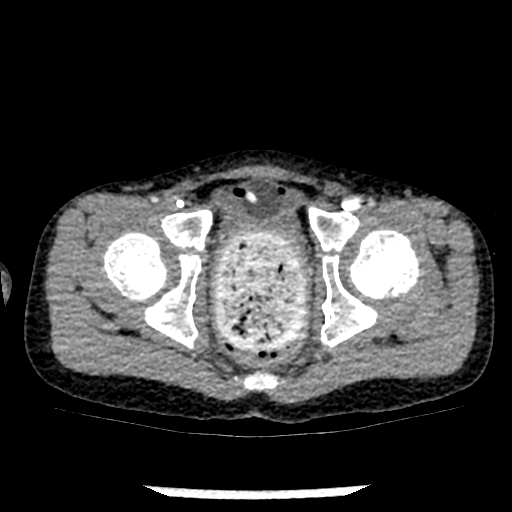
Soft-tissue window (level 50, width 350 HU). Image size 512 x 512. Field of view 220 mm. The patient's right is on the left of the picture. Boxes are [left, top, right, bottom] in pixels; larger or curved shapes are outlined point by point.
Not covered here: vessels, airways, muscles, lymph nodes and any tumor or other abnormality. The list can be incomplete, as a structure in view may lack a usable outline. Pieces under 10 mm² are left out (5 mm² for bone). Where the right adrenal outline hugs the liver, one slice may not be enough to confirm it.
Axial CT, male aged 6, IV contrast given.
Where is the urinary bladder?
Outline 250,180 265,180 286,186 301,192 303,199 289,215 265,224 239,219 213,203 212,193 215,190.
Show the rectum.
Outline 266,225 289,226 301,237 309,270 309,325 303,344 289,361 268,367 247,367 231,360 218,344 211,317 210,277 218,246 229,231 242,226.
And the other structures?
- Right femoral head: outline 129,233 143,234 153,239 158,246 159,260 165,268 165,277 161,287 149,297 130,298 126,296 115,285 106,271 104,259 109,246 118,238
- Left femoral head: outline 377,230 391,230 407,237 417,259 416,281 396,296 378,298 367,295 356,287 350,274 350,266 358,257 361,242 369,233
- Other bones: outline 181,254 196,255 201,261 201,269 195,281 195,299 191,312 197,335 193,340 193,346 190,348 152,327 145,320 146,309 153,306 164,294 179,285 181,279 179,256; [162, 210, 211, 250]; [244, 374, 277, 389]; [308, 207, 359, 251]; outline 336,255 338,256 338,277 342,287 350,295 374,310 377,315 375,322 369,327 330,347 321,340 321,329 325,323 322,304 327,297 322,265 324,256 333,257
- Outer skin contour: outline 240,150 277,150 305,156 408,184 458,208 481,233 493,271 493,341 485,366 477,378 460,391 429,403 387,413 346,414 294,424 252,418 199,421 124,411 83,401 45,381 34,368 26,349 24,289 38,243 50,219 69,200 97,186 160,174